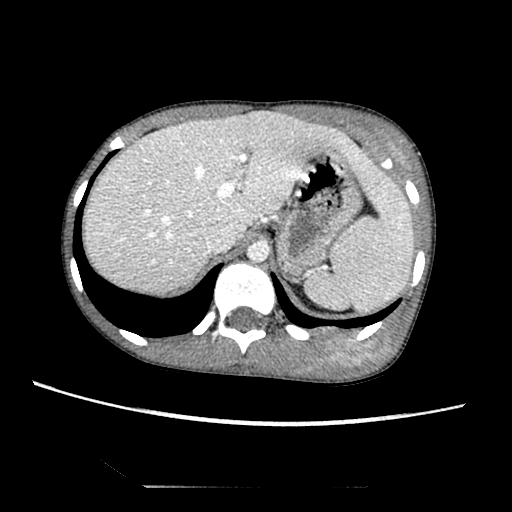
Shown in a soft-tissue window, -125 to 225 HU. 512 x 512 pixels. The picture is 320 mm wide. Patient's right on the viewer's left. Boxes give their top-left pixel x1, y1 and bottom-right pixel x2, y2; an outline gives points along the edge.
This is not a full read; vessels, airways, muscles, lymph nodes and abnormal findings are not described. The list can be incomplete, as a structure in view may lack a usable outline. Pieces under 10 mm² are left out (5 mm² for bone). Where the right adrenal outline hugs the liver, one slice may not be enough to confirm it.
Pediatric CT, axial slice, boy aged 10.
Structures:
- Right lung: outline [78, 214, 81, 249, 87, 264, 102, 280, 120, 290, 154, 300, 179, 298, 191, 292, 217, 267, 211, 298, 199, 322, 184, 333, 152, 336, 119, 327, 104, 315, 84, 288, 74, 256, 74, 228]
- Liver: outline [262, 110, 281, 112, 341, 132, 404, 194, 412, 216, 412, 261, 407, 281, 395, 297, 384, 302, 395, 269, 390, 230, 362, 189, 347, 159, 324, 144, 311, 151, 291, 193, 278, 209, 257, 217, 230, 247, 212, 253, 194, 278, 181, 289, 166, 294, 128, 289, 94, 268, 84, 244, 88, 201, 104, 170, 127, 146, 168, 126]
- Spinal canal: outline [237, 307, 248, 307, 254, 310, 257, 315, 257, 320, 252, 329, 248, 331, 238, 331, 232, 327, 230, 315, 232, 311]
- Left lung: outline [275, 281, 277, 281, 281, 285, 287, 299, 296, 310, 310, 318, 315, 318, 325, 323, 314, 325, 312, 327, 305, 327, 303, 325, 299, 325, 291, 321, 278, 300]; outline [389, 307, 391, 309, 387, 314, 380, 319, 367, 325, 343, 327, 333, 323, 334, 321, 352, 320, 354, 318, 364, 318, 367, 316, 372, 316]
- Stomach: outline [320, 146, 332, 149, 345, 160, 359, 190, 361, 207, 320, 261, 299, 275, 289, 276, 279, 262, 278, 236, 304, 169, 312, 153]
- Left adrenal gland: outline [280, 270, 286, 277, 291, 279, 301, 279, 302, 283, 297, 284, 287, 280, 280, 273]
- Spleen: outline [363, 216, 381, 219, 391, 241, 393, 268, 383, 300, 368, 311, 360, 311, 350, 304, 340, 310, 317, 303, 306, 292, 306, 282, 316, 273, 332, 272, 331, 250, 334, 243]
- Bones: x1=70 y1=259 x2=82 y2=290; x1=74 y1=181 x2=86 y2=205; x1=110 y1=137 x2=123 y2=149; x1=120 y1=330 x2=146 y2=345; x1=193 y1=312 x2=214 y2=334; outline [235, 264, 246, 264, 261, 270, 269, 279, 274, 300, 267, 313, 262, 313, 248, 305, 238, 305, 231, 309, 222, 320, 226, 328, 233, 328, 243, 334, 252, 329, 265, 332, 262, 338, 250, 342, 243, 352, 234, 339, 223, 336, 219, 332, 214, 334, 218, 330, 221, 320, 215, 300, 218, 278, 224, 269]; x1=286 y1=325 x2=308 y2=340; x1=356 y1=322 x2=381 y2=340; x1=382 y1=159 x2=391 y2=168; x1=405 y1=181 x2=419 y2=204; outline [419, 252, 423, 253, 424, 268, 418, 282, 412, 285, 413, 268, 416, 256]
- Skin surface: outline [216, 99, 252, 102, 332, 100, 364, 106, 393, 121, 421, 154, 435, 207, 433, 264, 409, 338, 395, 361, 379, 375, 360, 383, 323, 386, 159, 369, 112, 344, 78, 305, 64, 270, 62, 232, 68, 198, 81, 174, 110, 135, 124, 124, 171, 104]